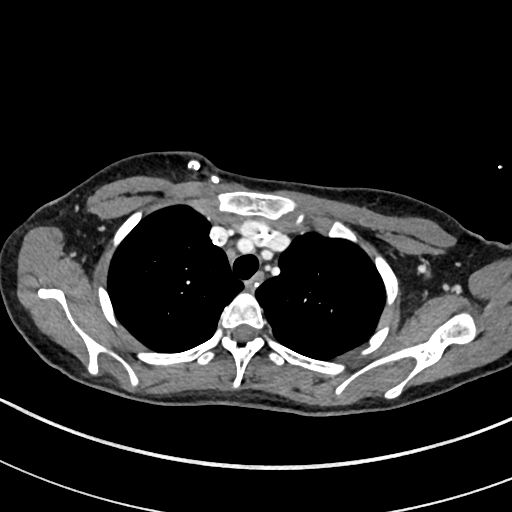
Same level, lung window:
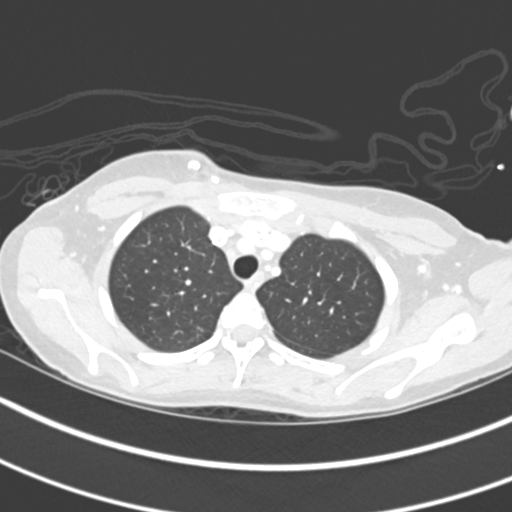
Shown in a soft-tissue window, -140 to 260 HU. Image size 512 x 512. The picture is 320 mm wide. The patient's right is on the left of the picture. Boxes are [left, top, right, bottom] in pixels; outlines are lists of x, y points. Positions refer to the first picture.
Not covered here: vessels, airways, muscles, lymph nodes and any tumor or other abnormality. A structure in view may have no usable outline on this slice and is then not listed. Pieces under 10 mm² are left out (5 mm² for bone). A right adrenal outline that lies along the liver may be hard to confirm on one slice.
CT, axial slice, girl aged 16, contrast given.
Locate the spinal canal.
Outline 241,324 246,324 250,326 253,331 253,337 248,342 240,343 233,339 233,329.
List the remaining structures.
Right lung: outline 171,206 187,206 209,223 207,236 223,251 232,271 236,260 242,258 243,276 238,279 243,286 221,310 215,330 208,339 182,351 157,351 143,343 118,318 108,292 108,274 112,259 124,239 147,216; about 54.1 cm² on this slice
Esophagus: [244, 270, 264, 291]
Left lung: outline 309,233 354,244 375,267 385,293 383,307 370,335 358,345 327,359 304,355 280,342 258,300 258,289 262,284 280,274 278,262 282,253 297,237; about 45.3 cm² on this slice
Skeleton: outline 41,288 61,290 64,294 68,311 74,323 85,334 106,350 100,351 96,356 96,373 91,373 88,369 88,349 83,338 66,315 63,306 55,298 41,298 37,294 38,290; outline 100,288 102,288 106,292 109,298 113,318 116,324 115,325 110,323 104,315 99,299 98,291; outline 110,352 119,357 130,367 137,378 137,383 135,385 132,384 130,376 125,366; outline 138,212 141,214 141,216 137,223 118,243 115,244 114,238 118,230 132,215; outline 218,330 221,331 221,335 215,345 206,350 207,352 210,352 212,356 204,364 199,363 197,357 189,361 178,362 174,364 152,364 142,360 138,356 140,353 177,354 185,352 206,342; outline 231,192 252,192 279,196 282,198 287,198 294,204 294,206 291,210 283,213 275,219 271,219 263,215 243,215 232,211 221,210 219,208 219,195; outline 243,293 251,295 260,309 263,324 259,328 247,323 240,323 234,327 225,327 222,324 222,315 225,309 240,294; outline 226,336 235,342 235,346 237,348 244,348 248,342 252,341 257,337 261,338 263,341 262,345 251,356 246,364 240,382 236,387 233,384 237,374 236,362 233,354 222,343 222,338; outline 270,341 275,342 307,358 338,364 343,366 343,368 338,373 327,374 309,369 301,365 293,364 285,358 282,359 282,363 278,364 270,357 272,353 278,356 280,355 270,345; outline 336,222 338,222 349,230 354,235 355,239 353,240 342,236 331,236 329,233; outline 460,314 467,314 472,319 475,326 473,338 466,343 448,344 439,359 408,379 396,396 386,397 385,394 388,390 404,381 412,372 417,363 417,360 413,356 402,357 371,367 358,374 338,394 336,393 336,389 357,372 377,360 426,342 440,326; outline 385,327 388,329 388,331 380,345 373,351 364,354 362,352 370,346 371,338 378,331; outline 378,257 380,257 389,266 397,282 397,293 391,303 388,302 386,286 376,266 375,261
Outer skin contour: outline 146,152 194,152 219,168 260,179 388,190 434,206 480,236 510,242 510,367 406,407 338,417 304,417 230,404 150,405 105,393 67,377 30,346 1,306 1,243 51,200 112,163